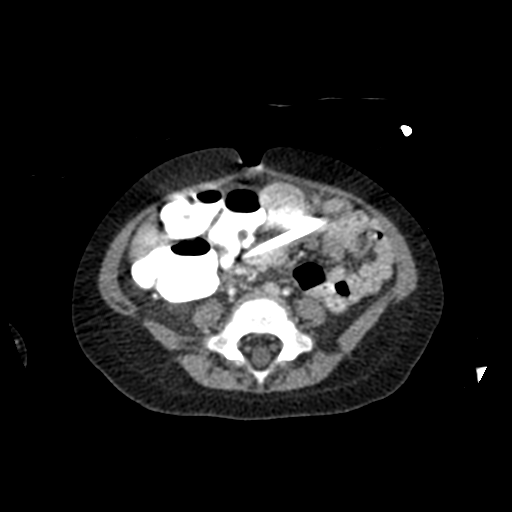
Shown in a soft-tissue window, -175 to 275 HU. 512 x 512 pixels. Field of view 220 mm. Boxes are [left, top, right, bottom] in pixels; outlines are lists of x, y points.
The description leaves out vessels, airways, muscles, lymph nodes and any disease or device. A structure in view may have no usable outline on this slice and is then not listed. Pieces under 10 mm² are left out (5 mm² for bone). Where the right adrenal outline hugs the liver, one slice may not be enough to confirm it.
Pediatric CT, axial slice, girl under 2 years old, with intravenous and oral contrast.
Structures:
Liver at outline 152,213 155,214 158,228 155,240 144,252 131,262 129,262 128,252 134,235 142,221. The large intestine is at outline 220,186 259,188 259,201 267,212 267,218 257,237 232,264 218,290 209,297 184,303 152,299 134,282 130,266 160,236 160,208 184,194; outline 302,260 315,260 326,265 338,266 353,280 365,296 343,314 336,315 332,313 321,301 301,292 291,281 289,277 291,268. Small intestine: outline 277,178 347,199 378,221 394,254 393,273 378,292 367,295 351,276 350,272 362,262 348,251 344,253 343,261 336,262 301,248 279,267 267,271 257,271 240,259 259,239 269,217 268,209 261,200 261,190. Bones: outline 270,302 275,302 283,308 286,317 296,330 309,338 311,341 309,349 301,351 291,360 277,361 283,347 280,338 273,333 254,331 242,335 236,343 244,360 242,362 230,360 219,351 208,347 208,341 224,330 232,320 236,310 248,303. Skin surface: outline 280,147 308,148 345,162 385,189 417,221 434,251 443,290 441,314 429,342 398,388 377,401 342,413 240,420 167,414 138,404 95,367 76,337 72,322 72,292 78,265 90,238 122,194 144,174 167,160 207,148 225,148 244,158 254,159.